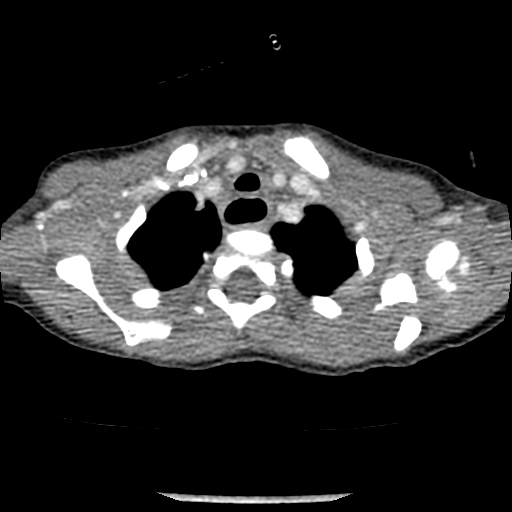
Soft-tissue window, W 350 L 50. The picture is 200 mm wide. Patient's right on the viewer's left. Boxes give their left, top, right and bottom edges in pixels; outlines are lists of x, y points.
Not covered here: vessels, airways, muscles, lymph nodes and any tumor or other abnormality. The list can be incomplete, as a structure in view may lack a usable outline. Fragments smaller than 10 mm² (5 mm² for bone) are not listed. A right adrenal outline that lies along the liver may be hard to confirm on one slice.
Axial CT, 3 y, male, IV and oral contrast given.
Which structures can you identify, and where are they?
Right lung: outline (174, 193) (191, 195) (196, 212) (208, 203) (211, 204) (219, 223) (220, 236) (214, 247) (202, 251) (201, 261) (189, 279) (164, 289) (153, 282) (146, 269) (132, 256) (128, 245) (151, 211). The esophagus is at left=220, top=194, right=273, bottom=228. The vertebral canal is at left=224, top=268, right=259, bottom=301. Left lung at outline (313, 207) (322, 208) (331, 215) (339, 228) (340, 236) (352, 247) (355, 257) (353, 270) (326, 293) (314, 293) (302, 288) (296, 274) (294, 258) (278, 247) (272, 234) (277, 224) (297, 226) (307, 222) (310, 217) (308, 210). Bone at outline (76, 255) (82, 255) (88, 261) (93, 284) (104, 304) (114, 314) (128, 322) (159, 322) (170, 327) (169, 333) (163, 338) (145, 338) (133, 345) (129, 345) (126, 342) (121, 328) (93, 298) (58, 275) (56, 271) (58, 263) (61, 260); left=116, top=205, right=145, bottom=250; left=132, top=288, right=158, bottom=308; left=167, top=144, right=197, bottom=171; outline (211, 289) (218, 289) (225, 296) (230, 304) (244, 303) (251, 305) (261, 297) (264, 294) (263, 293) (272, 296) (275, 300) (268, 308) (253, 314) (246, 320) (241, 327) (238, 327) (234, 324) (231, 317) (221, 307) (213, 302) (209, 297) (208, 291); outline (242, 230) (254, 230) (260, 232) (268, 236) (271, 241) (271, 247) (267, 251) (259, 255) (249, 256) (251, 260) (257, 259) (260, 262) (268, 262) (274, 267) (275, 280) (271, 285) (262, 281) (247, 264) (239, 265) (223, 278) (219, 278) (214, 274) (213, 267) (220, 256) (223, 255) (227, 257) (235, 254) (241, 256) (244, 255) (231, 245) (227, 239) (228, 235); left=281, top=260, right=292, bottom=275; outline (299, 137) (306, 138) (309, 140) (325, 162) (328, 169) (328, 174) (325, 178) (320, 178) (312, 174) (303, 168) (285, 152) (284, 144) (286, 141) (289, 139); left=313, top=296, right=340, bottom=318; left=356, top=238, right=373, bottom=275; outline (399, 273) (404, 273) (410, 278) (414, 286) (417, 299) (416, 301) (399, 301) (390, 305) (385, 305) (380, 309) (376, 309) (376, 306) (382, 302) (380, 292) (383, 284) (386, 280) (393, 278); left=394, top=316, right=421, bottom=350; left=426, top=241, right=458, bottom=291; left=460, top=262, right=467, bottom=273. Body surface (skin) at outline (277, 121) (314, 124) (364, 146) (418, 162) (510, 209) (511, 282) (507, 300) (510, 307) (500, 320) (467, 343) (399, 367) (340, 376) (315, 375) (257, 363) (181, 370) (75, 346) (56, 337) (1, 297) (4, 293) (0, 272) (1, 220) (28, 195) (42, 172) (57, 158) (82, 149) (142, 139) (186, 125).